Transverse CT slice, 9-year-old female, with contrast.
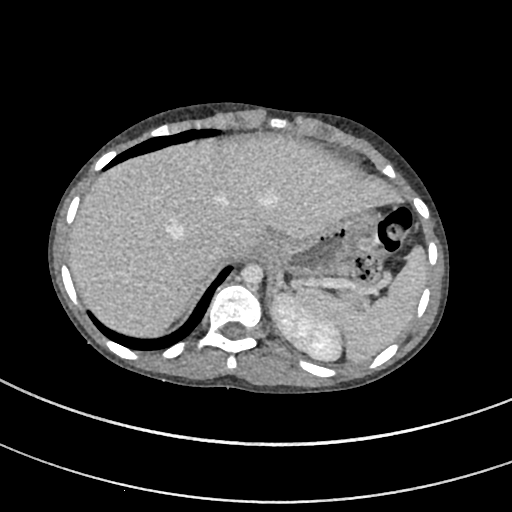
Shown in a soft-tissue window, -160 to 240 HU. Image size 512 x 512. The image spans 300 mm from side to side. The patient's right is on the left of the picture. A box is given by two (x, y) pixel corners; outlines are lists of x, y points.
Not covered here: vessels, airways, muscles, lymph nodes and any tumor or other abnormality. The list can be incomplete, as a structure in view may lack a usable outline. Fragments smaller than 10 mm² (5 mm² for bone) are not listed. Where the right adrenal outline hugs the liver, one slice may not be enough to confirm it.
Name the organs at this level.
Spinal canal, right lung, esophagus, liver, spleen, stomach, pancreas, large intestine, left adrenal gland and left kidney.
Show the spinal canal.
At (221, 322)-(245, 339).
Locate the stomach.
Outline (368, 210) (377, 212) (373, 225) (366, 235) (357, 237) (351, 243) (341, 264) (332, 273) (318, 277) (303, 276) (292, 273) (283, 266) (282, 257) (292, 245) (304, 242) (336, 224).
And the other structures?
Right lung: outline (228, 267) (229, 270) (227, 274) (213, 290) (211, 298) (197, 324) (184, 337) (170, 345) (160, 347) (158, 349) (135, 349) (111, 339) (102, 332) (98, 325) (99, 324) (116, 334) (138, 340) (157, 340) (159, 338) (169, 336) (179, 330) (188, 321) (206, 291) (220, 275) (220, 273); outline (190, 130) (213, 131) (215, 133) (205, 136) (198, 135) (187, 141) (172, 143) (164, 147) (154, 149) (152, 151) (146, 151) (138, 155) (133, 155) (114, 164) (112, 163) (113, 160) (119, 154) (151, 138) (157, 138) (159, 136) (173, 136) (175, 134) (187, 132)
Esophagus: (262, 233)-(287, 254)
Liver: outline (232, 135) (286, 136) (308, 142) (383, 181) (402, 199) (374, 205) (298, 239) (265, 230) (247, 250) (225, 259) (208, 271) (173, 320) (162, 330) (152, 335) (137, 336) (110, 327) (81, 298) (69, 264) (72, 229) (89, 189) (105, 171) (128, 160) (175, 146)
Spleen: outline (416, 245) (425, 253) (427, 281) (410, 322) (397, 338) (367, 363) (348, 361) (346, 343) (339, 326) (326, 315) (308, 311) (296, 292) (300, 287) (324, 290) (348, 306) (364, 310) (387, 293)
Pancreas: (337, 266)-(347, 276); (340, 290)-(369, 307)
Large intestine: outline (400, 205) (408, 206) (414, 217) (412, 227) (403, 246) (397, 253) (385, 260) (381, 276) (377, 282) (365, 285) (354, 281) (348, 272) (348, 256) (355, 241) (359, 238) (368, 237) (385, 213)
Left adrenal gland: (272, 272)-(290, 293)
Left kidney: outline (280, 293) (293, 296) (308, 314) (323, 317) (337, 328) (342, 341) (342, 352) (337, 360) (322, 361) (314, 359) (299, 351) (283, 335) (275, 324) (271, 313) (272, 300)
Bones: (62, 266)-(76, 302); (67, 197)-(79, 222); (95, 151)-(115, 170); (107, 341)-(136, 359); (152, 126)-(168, 135); (163, 343)-(183, 357); outline (229, 286) (241, 286) (251, 293) (259, 305) (259, 319) (253, 326) (246, 326) (238, 320) (228, 320) (214, 331) (232, 341) (249, 337) (256, 343) (253, 347) (236, 352) (227, 351) (210, 344) (199, 346) (200, 341) (210, 330) (210, 311) (216, 296) (224, 288); (227, 357)-(235, 368); (272, 120)-(285, 127); outline (301, 361) (330, 369) (334, 373) (329, 376) (318, 376) (304, 369) (300, 365); (370, 345)-(397, 367); (383, 166)-(394, 177); (414, 198)-(428, 217); (418, 289)-(429, 316); (428, 243)-(437, 264)
Skin surface: outline (212, 102) (238, 102) (348, 118) (385, 140) (416, 173) (443, 226) (449, 258) (449, 282) (437, 327) (426, 343) (402, 365) (364, 385) (327, 393) (254, 393) (223, 387) (189, 387) (152, 379) (114, 363) (96, 349) (72, 322) (56, 294) (48, 265) (50, 228) (66, 188) (93, 156) (133, 125) (166, 110)